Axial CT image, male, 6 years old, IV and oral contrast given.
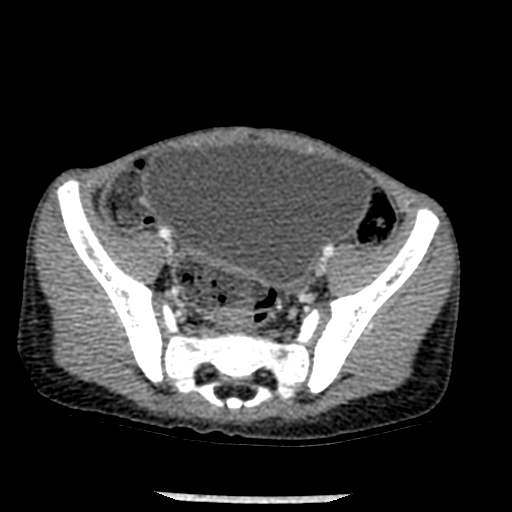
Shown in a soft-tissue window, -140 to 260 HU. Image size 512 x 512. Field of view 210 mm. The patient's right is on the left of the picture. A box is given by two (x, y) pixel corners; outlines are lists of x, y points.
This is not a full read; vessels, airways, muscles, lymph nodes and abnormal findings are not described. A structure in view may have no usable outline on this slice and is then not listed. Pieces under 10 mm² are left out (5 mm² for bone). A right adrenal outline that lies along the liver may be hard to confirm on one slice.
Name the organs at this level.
Large intestine and urinary bladder.
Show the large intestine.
Outline (140, 155) (145, 155) (147, 158) (141, 176) (143, 195) (148, 208) (157, 219) (157, 223) (138, 232) (119, 232) (112, 229) (100, 214) (98, 197) (106, 181) (123, 165); outline (179, 250) (279, 288) (284, 294) (280, 310) (267, 322) (249, 328) (222, 327) (194, 315) (180, 301) (174, 287) (172, 262) (174, 254); outline (377, 182) (382, 185) (393, 202) (398, 213) (398, 222) (393, 235) (385, 245) (381, 247) (365, 247) (355, 243) (353, 235) (364, 217) (372, 186).
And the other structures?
- Urinary bladder: outline (250, 139) (279, 142) (337, 158) (356, 168) (367, 182) (368, 195) (360, 219) (347, 233) (320, 251) (303, 287) (289, 288) (186, 250) (169, 235) (146, 197) (145, 171) (157, 153) (182, 146)
- Skeleton: outline (71, 180) (77, 182) (83, 213) (100, 245) (120, 270) (151, 292) (151, 305) (161, 338) (159, 357) (162, 378) (159, 381) (151, 380) (136, 361) (126, 330) (111, 300) (70, 240) (57, 191); (163, 305)-(176, 331); outline (228, 335) (242, 335) (282, 346) (302, 345) (308, 354) (305, 378) (287, 385) (292, 391) (284, 397) (278, 390) (280, 382) (270, 367) (262, 365) (247, 375) (232, 376) (223, 373) (210, 361) (203, 361) (192, 372) (193, 384) (197, 388) (213, 384) (213, 394) (222, 404) (212, 403) (196, 390) (181, 391) (176, 385) (177, 380) (166, 371) (165, 354) (171, 338) (180, 336) (201, 340); (227, 388)-(270, 408); (298, 310)-(319, 342); outline (421, 209) (429, 210) (438, 220) (421, 260) (367, 322) (331, 382) (318, 392) (311, 391) (308, 382) (314, 351) (332, 316) (330, 303) (357, 293) (385, 270) (410, 236)
- Outer skin contour: outline (217, 126) (273, 127) (314, 136) (369, 161) (429, 195) (443, 208) (457, 239) (461, 287) (451, 374) (445, 392) (433, 408) (413, 419) (368, 431) (317, 440) (272, 441) (159, 428) (79, 411) (51, 400) (36, 385) (20, 353) (17, 324) (26, 237) (36, 205) (46, 188) (68, 170) (101, 164) (165, 138)